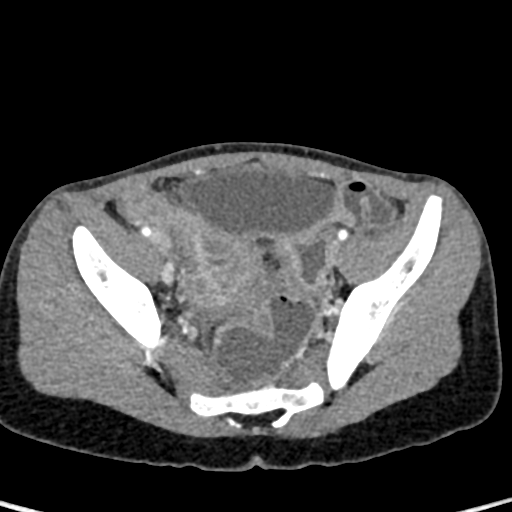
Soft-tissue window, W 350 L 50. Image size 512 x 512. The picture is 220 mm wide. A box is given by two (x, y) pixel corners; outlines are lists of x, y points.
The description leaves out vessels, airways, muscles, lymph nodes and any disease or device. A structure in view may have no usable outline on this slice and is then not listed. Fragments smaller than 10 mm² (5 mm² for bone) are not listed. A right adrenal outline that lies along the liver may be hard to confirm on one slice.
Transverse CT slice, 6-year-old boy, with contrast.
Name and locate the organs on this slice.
Small intestine: outline (135, 188) (153, 191) (182, 207) (212, 234) (247, 245) (257, 259) (257, 275) (251, 288) (234, 301) (218, 307) (193, 300) (184, 286) (183, 255) (176, 238) (160, 225) (135, 225) (119, 213) (116, 197)
Urinary bladder: outline (238, 168) (272, 170) (323, 182) (334, 189) (336, 206) (323, 221) (298, 235) (220, 235) (204, 225) (186, 204) (179, 193) (179, 185) (189, 178)
Rectum: outline (229, 321) (258, 326) (276, 339) (283, 352) (283, 368) (278, 377) (260, 385) (236, 388) (218, 375) (212, 362) (213, 340) (217, 329)
Large intestine: outline (348, 179) (361, 180) (375, 188) (393, 204) (396, 216) (390, 225) (365, 230) (335, 223) (323, 286) (314, 296) (317, 322) (308, 340) (288, 361) (279, 340) (259, 313) (266, 298) (284, 289) (274, 243) (303, 236) (324, 223) (338, 207) (338, 184)
Bones: outline (79, 226) (83, 226) (92, 235) (114, 263) (148, 289) (160, 321) (159, 338) (154, 347) (146, 347) (130, 334) (88, 287) (77, 266) (73, 250) (73, 235); outline (311, 383) (316, 383) (321, 388) (323, 393) (322, 401) (294, 412) (283, 425) (278, 427) (275, 427) (273, 423) (287, 412) (284, 407) (276, 407) (256, 413) (225, 411) (214, 415) (201, 415) (191, 407) (191, 396) (193, 394) (199, 394) (207, 398) (219, 398) (269, 388) (301, 390); outline (432, 195) (441, 199) (441, 212) (429, 261) (395, 303) (376, 340) (344, 384) (333, 388) (327, 362) (344, 304) (356, 287) (377, 279) (401, 255)
Skin surface: outline (220, 142) (277, 142) (318, 148) (389, 169) (439, 178) (465, 198) (480, 222) (489, 247) (502, 354) (501, 390) (494, 408) (484, 420) (439, 441) (368, 461) (285, 471) (237, 472) (105, 459) (41, 443) (1, 428) (1, 256) (31, 211) (48, 194) (66, 184) (115, 172) (185, 148)